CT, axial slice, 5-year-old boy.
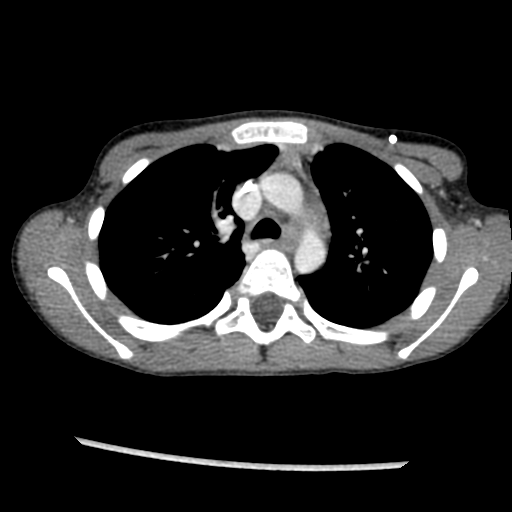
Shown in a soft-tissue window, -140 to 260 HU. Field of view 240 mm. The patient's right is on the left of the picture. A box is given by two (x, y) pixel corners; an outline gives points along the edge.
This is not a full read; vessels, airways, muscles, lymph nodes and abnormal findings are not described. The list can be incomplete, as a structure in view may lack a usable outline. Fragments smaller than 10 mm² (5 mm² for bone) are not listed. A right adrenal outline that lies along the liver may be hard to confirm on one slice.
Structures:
Spinal canal at (251, 292)-(282, 324). The right lung is at outline (197, 142) (208, 142) (225, 150) (259, 144) (275, 147) (272, 163) (258, 176) (237, 187) (231, 205) (219, 221) (223, 238) (244, 253) (245, 266) (239, 279) (206, 314) (176, 324) (147, 321) (122, 305) (108, 288) (97, 258) (98, 235) (106, 207) (118, 190) (158, 157). Left lung: outline (338, 143) (358, 148) (388, 165) (417, 195) (431, 226) (431, 260) (414, 298) (395, 315) (365, 327) (336, 323) (322, 316) (313, 308) (300, 284) (302, 276) (312, 274) (324, 265) (333, 235) (326, 206) (312, 176) (312, 162) (326, 147). The esophagus is at (271, 235)-(293, 254). Skeleton at outline (51, 267) (58, 267) (65, 272) (79, 302) (85, 311) (106, 334) (114, 340) (123, 344) (132, 353) (130, 357) (121, 357) (116, 348) (88, 321) (72, 298) (70, 293) (60, 283) (52, 279) (48, 275) (47, 271); outline (87, 263) (94, 264) (101, 273) (106, 288) (105, 296) (102, 299) (95, 293) (89, 282) (86, 273); (88, 207)-(103, 239); outline (226, 292) (230, 295) (229, 307) (208, 325) (204, 323) (192, 325) (181, 330) (175, 336) (164, 340) (151, 341) (136, 337) (126, 330) (119, 321) (121, 316) (128, 316) (153, 324) (169, 326) (184, 324) (197, 320) (209, 313) (217, 306); (123, 159)-(148, 182); outline (241, 297) (245, 297) (248, 300) (250, 313) (260, 331) (264, 333) (272, 331) (283, 313) (285, 305) (290, 304) (297, 316) (314, 330) (315, 335) (313, 339) (307, 343) (289, 330) (268, 343) (258, 343) (242, 331) (231, 331) (218, 334) (216, 331) (216, 323) (227, 317) (237, 308) (238, 300); (232, 121)-(307, 146); (239, 250)-(300, 301); outline (304, 301) (307, 302) (314, 312) (329, 322) (358, 330) (384, 332) (386, 335) (385, 338) (376, 343) (369, 344) (356, 344) (326, 338) (304, 314); (395, 164)-(422, 192); outline (470, 267) (473, 267) (478, 273) (478, 278) (476, 281) (462, 292) (440, 324) (429, 335) (424, 338) (405, 358) (400, 357) (398, 353) (402, 349) (415, 342) (437, 321) (447, 309) (457, 291) (464, 272); outline (429, 287) (433, 287) (435, 289) (435, 293) (428, 308) (418, 318) (412, 318) (411, 307) (414, 301) (426, 288); (433, 229)-(446, 261). The outer skin contour is at outline (258, 109) (302, 111) (356, 124) (419, 131) (455, 145) (465, 159) (474, 193) (485, 203) (510, 215) (511, 279) (507, 302) (452, 352) (409, 367) (369, 374) (155, 376) (91, 357) (53, 334) (24, 299) (12, 270) (14, 240) (28, 217) (40, 208) (74, 194) (88, 178) (106, 144) (128, 128) (157, 120).